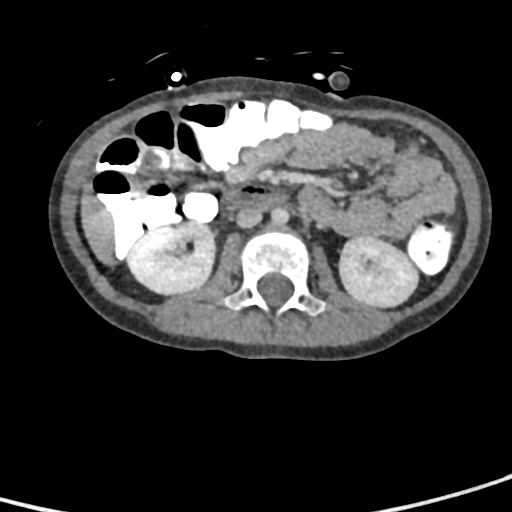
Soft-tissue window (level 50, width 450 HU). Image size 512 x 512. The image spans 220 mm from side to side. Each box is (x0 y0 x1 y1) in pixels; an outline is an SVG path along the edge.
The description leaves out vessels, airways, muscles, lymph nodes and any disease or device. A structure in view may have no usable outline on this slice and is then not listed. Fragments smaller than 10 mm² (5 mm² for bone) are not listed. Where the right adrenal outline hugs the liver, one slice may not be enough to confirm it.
Axial CT, girl aged 4, contrast given.
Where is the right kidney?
Outline M189 220L207 226L213 237L214 258L206 281L195 289L180 293L163 294L150 289L137 279L128 265L130 248L139 238L156 228Z.
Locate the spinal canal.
Outline M272 274L287 279L292 286V293L289 298L284 303L277 306H272L265 301L258 290V284L260 280L264 276Z.
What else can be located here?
- Liver: outline M88 180L91 182V187L95 196L104 205L113 219V252L117 262L112 267L106 266L98 259L90 247L84 233L80 204L82 188L84 183Z
- Large intestine: outline M113 169L138 179H160L170 175L200 178L202 181L191 184L189 190L214 196L217 212L209 222L188 218L155 227L135 239L125 259L121 260L115 253L114 216L93 186L95 174Z; outline M238 100H285L303 110L323 112L334 123L325 129L305 128L296 133L287 132L278 138H266L255 147L246 146L239 163L225 171H218L205 162L193 128L179 117L178 111L187 103L214 101L231 107Z; outline M424 220L443 222L452 230L447 265L443 270L433 275L425 274L408 253L410 236L416 225Z
- Small intestine: outline M164 108L170 109L190 127L201 160L219 173H226L238 165L247 148H258L266 140L277 141L286 134L295 136L306 130L323 132L334 126L335 121L361 126L383 137L410 138L428 157L440 161L455 184L458 193L454 213L428 214L402 239L341 235L331 226L315 221L303 207L290 201L264 211L241 208L232 216H226L220 210L225 184L217 180H206L188 173L140 177L116 167L95 170L98 153L119 130L146 114Z with a hole M367 157L384 167L385 194L392 201L361 199L351 202L345 212L330 195L313 185L291 190L256 185L250 181L256 171L268 162L281 161L295 168L328 169L344 160L360 165Z
- Left kidney: outline M356 237L386 242L402 251L411 260L418 273V282L413 293L404 302L393 307H380L357 301L348 293L340 277L339 261L345 243Z
- Skeleton: outline M269 232L290 234L304 245L308 260L305 285L309 295L301 294L297 300L313 313L321 307L322 302L324 305L321 311L313 315L306 309L290 307L279 312L295 290L293 282L280 271L281 262L275 270L266 272L256 282L257 292L265 302L266 309L257 304L242 305L235 309L225 303L224 300L228 297L229 302L236 306L252 297L249 288L241 291L244 282L241 257L250 240Z
- Outer skin contour: outline M224 76L287 80L344 99L361 94L391 98L439 118L469 145L487 180L491 198V229L485 256L475 278L442 317L390 347L361 357L337 361L252 359L218 351L180 349L149 341L113 325L84 300L60 264L48 221L52 182L66 151L91 124L139 98L204 78Z